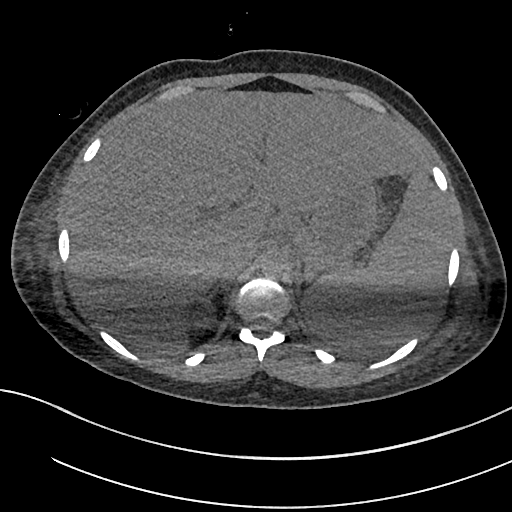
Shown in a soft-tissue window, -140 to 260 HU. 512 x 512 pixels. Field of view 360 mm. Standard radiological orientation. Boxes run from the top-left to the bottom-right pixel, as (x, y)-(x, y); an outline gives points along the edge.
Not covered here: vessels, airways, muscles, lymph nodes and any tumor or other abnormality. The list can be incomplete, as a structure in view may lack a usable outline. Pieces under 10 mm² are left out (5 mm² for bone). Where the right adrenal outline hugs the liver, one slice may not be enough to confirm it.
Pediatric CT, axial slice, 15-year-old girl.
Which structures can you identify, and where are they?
| Structure | Location |
|---|---|
| Liver | outline (226, 91) (313, 94) (355, 105) (385, 125) (425, 169) (353, 179) (317, 198) (300, 216) (293, 239) (267, 247) (238, 276) (218, 281) (191, 302) (186, 316) (187, 344) (178, 359) (169, 363) (147, 361) (110, 333) (93, 327) (70, 294) (67, 283) (70, 238) (65, 223) (70, 193) (80, 172) (96, 156) (103, 143) (140, 113) (171, 100) |
| Right kidney | (189, 299)-(215, 331) |
| Right adrenal | (213, 283)-(229, 303) |
| Vertebral canal | (250, 316)-(273, 334) |
| Left adrenal | (295, 284)-(301, 299) |
| Stomach | outline (361, 179) (370, 179) (375, 196) (374, 235) (368, 247) (350, 261) (320, 264) (306, 260) (297, 244) (299, 225) (306, 211) (324, 196) |
| Spleen | outline (416, 171) (425, 173) (441, 194) (451, 227) (447, 293) (439, 322) (429, 333) (414, 337) (384, 356) (359, 358) (342, 353) (324, 344) (307, 329) (302, 315) (302, 298) (319, 276) (329, 270) (361, 262) (378, 246) (390, 229) (408, 181) |
| Pancreas | outline (303, 261) (306, 261) (315, 266) (334, 267) (328, 268) (320, 272) (308, 282) (305, 280) (303, 275) |
| Bone | (58, 230)-(69, 260); (84, 140)-(99, 160); outline (102, 332) (120, 343) (136, 359) (127, 357) (116, 351) (104, 340) (101, 335); (164, 86)-(190, 100); (186, 353)-(203, 366); (238, 278)-(287, 319); outline (243, 328) (248, 329) (255, 338) (260, 340) (269, 338) (275, 331) (282, 334) (284, 338) (281, 342) (269, 346) (265, 350) (263, 357) (260, 360) (258, 358) (258, 351) (256, 347) (252, 343) (245, 342) (240, 338) (240, 333); (316, 350)-(333, 363); outline (354, 92) (365, 94) (376, 100) (383, 107) (383, 110) (378, 111) (368, 105) (355, 101) (351, 96); outline (412, 340) (416, 341) (415, 345) (403, 357) (385, 365) (375, 368) (371, 367) (372, 365) (387, 359) (401, 347); (433, 167)-(446, 190); (448, 250)-(458, 283) |
| Body surface (skin) | outline (247, 50) (309, 52) (374, 70) (406, 90) (455, 151) (473, 183) (497, 241) (509, 295) (499, 328) (489, 344) (450, 375) (432, 385) (388, 399) (326, 409) (224, 407) (198, 403) (139, 387) (85, 363) (69, 353) (34, 318) (22, 300) (10, 265) (16, 221) (34, 181) (80, 120) (113, 92) (153, 66) (182, 58) (217, 58) |